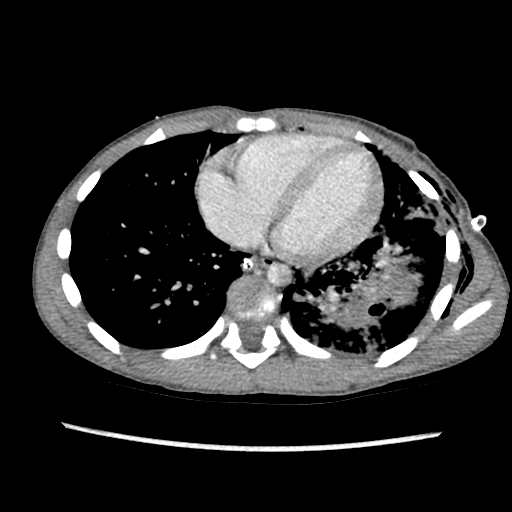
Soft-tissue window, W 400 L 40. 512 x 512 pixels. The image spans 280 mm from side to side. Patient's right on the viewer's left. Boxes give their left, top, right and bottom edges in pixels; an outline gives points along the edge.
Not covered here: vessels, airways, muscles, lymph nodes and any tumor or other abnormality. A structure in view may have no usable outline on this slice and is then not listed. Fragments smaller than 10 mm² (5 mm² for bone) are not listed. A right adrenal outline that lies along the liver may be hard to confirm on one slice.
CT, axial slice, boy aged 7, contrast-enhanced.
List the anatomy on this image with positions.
Spinal canal: outline (248, 324) (256, 324) (262, 330) (262, 337) (260, 341) (257, 345) (252, 347) (244, 344) (241, 337) (242, 329). Right lung at outline (206, 130) (237, 136) (233, 142) (213, 153) (209, 148) (205, 151) (198, 166) (193, 194) (206, 229) (231, 251) (246, 254) (239, 265) (241, 274) (228, 286) (220, 315) (196, 339) (182, 345) (152, 349) (125, 345) (90, 315) (70, 272) (70, 229) (74, 216) (101, 175) (128, 152) (174, 136); 77.7 cm². The left lung is at outline (367, 144) (376, 145) (403, 166) (419, 190) (435, 204) (439, 227) (445, 236) (445, 267) (429, 310) (411, 335) (380, 353) (348, 355) (320, 347) (300, 336) (279, 312) (279, 304) (281, 290) (290, 280) (294, 268) (319, 266) (349, 251) (371, 232) (382, 205) (383, 186) (380, 171) with a hole (385, 247) (393, 251) (411, 276) (413, 287) (410, 297) (401, 303) (385, 299) (372, 304) (366, 319) (359, 324) (341, 322) (327, 314) (321, 306) (326, 295) (330, 291) (349, 292) (356, 283) (365, 279); 45.8 cm². Heart at outline (278, 132) (312, 132) (343, 138) (364, 148) (378, 164) (383, 182) (381, 209) (370, 232) (351, 249) (316, 262) (290, 261) (235, 247) (219, 238) (205, 222) (197, 186) (206, 163) (234, 142); 59.0 cm². The esophagus is at left=240, top=256, right=256, bottom=272. Bones: left=57, top=229, right=70, bottom=257; outline (64, 274) (67, 274) (72, 279) (79, 292) (80, 300) (75, 305) (72, 305) (68, 301) (64, 293) (62, 287) (62, 276); left=77, top=172, right=99, bottom=200; outline (91, 322) (99, 326) (117, 342) (117, 353) (108, 349) (92, 334) (88, 327) (88, 324); left=145, top=128, right=165, bottom=143; outline (220, 318) (222, 318) (224, 322) (223, 329) (209, 342) (204, 351) (196, 355) (178, 359) (170, 359) (164, 356) (164, 353) (167, 350) (189, 344) (203, 336) (214, 326); outline (231, 323) (235, 324) (238, 329) (238, 335) (241, 343) (236, 351) (239, 353) (247, 354) (260, 353) (265, 351) (267, 349) (263, 345) (262, 340) (266, 331) (265, 329) (269, 326) (274, 329) (275, 334) (279, 340) (279, 343) (274, 347) (274, 351) (263, 361) (255, 367) (250, 368) (239, 361) (231, 353) (230, 349) (222, 344) (222, 341) (228, 334) (229, 325); outline (242, 118) (250, 118) (253, 120) (257, 120) (260, 118) (268, 118) (273, 121) (275, 125) (271, 129) (266, 130) (261, 130) (255, 127) (249, 130) (239, 129) (237, 123); outline (283, 318) (287, 320) (291, 328) (298, 336) (318, 348) (324, 350) (327, 352) (328, 355) (324, 358) (317, 358) (299, 353) (281, 330) (280, 325) (281, 320); left=355, top=131, right=369, bottom=141; outline (411, 338) (415, 339) (416, 344) (407, 354) (386, 366) (380, 367) (376, 365) (385, 351); left=410, top=171, right=438, bottom=198; outline (447, 285) (451, 285) (452, 287) (451, 295) (443, 311) (436, 319) (433, 316) (431, 306) (437, 294); outline (450, 230) (453, 231) (458, 239) (460, 250) (459, 257) (455, 261) (449, 260) (446, 256) (446, 235); outline (485, 301) (489, 301) (490, 306) (483, 313) (459, 329) (455, 328) (454, 322) (460, 315) (469, 308). Skin surface at outline (217, 105) (245, 110) (293, 107) (349, 114) (395, 130) (414, 142) (479, 216) (510, 279) (510, 299) (494, 340) (478, 354) (453, 367) (334, 397) (225, 396) (172, 391) (107, 371) (64, 346) (40, 318) (32, 290) (36, 246) (57, 199) (99, 151) (134, 128) (165, 114).